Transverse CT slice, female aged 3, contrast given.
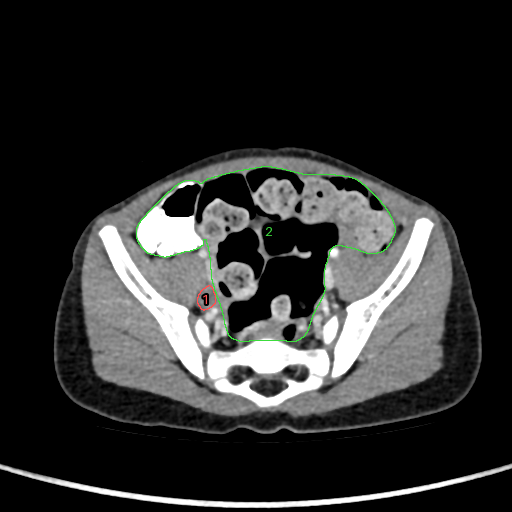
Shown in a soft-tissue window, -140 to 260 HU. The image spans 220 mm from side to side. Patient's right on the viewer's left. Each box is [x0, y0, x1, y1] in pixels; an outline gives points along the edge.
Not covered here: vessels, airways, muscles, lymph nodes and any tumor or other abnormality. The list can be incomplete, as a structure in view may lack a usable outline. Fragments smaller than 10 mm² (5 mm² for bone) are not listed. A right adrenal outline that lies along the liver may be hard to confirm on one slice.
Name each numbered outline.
1: gonad
2: large bowel
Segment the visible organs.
Large bowel: outline 261,166 303,174 355,178 381,201 395,226 391,242 381,252 366,253 341,245 330,250 324,270 323,296 307,332 296,341 239,341 228,335 211,279 205,239 203,245 196,249 163,257 147,253 136,238 140,220 178,183 184,180 201,183 221,174
Gonad: [197, 285, 215, 310]
Bone: outline 423,218 430,222 431,230 421,260 407,284 380,314 349,367 339,375 326,374 313,389 268,406 223,391 208,375 198,376 185,366 155,317 116,272 100,235 103,228 113,227 145,280 162,297 186,309 192,328 199,322 206,326 209,340 200,349 204,363 213,353 234,352 258,341 280,342 306,352 320,350 331,357 335,344 325,339 325,325 334,319 342,326 348,307 373,293 385,281 402,256 415,224 with a hole 291,363 305,365 309,370 308,377 302,382 290,382 282,392 272,397 256,393 247,383 231,384 226,378 227,370 234,364 273,373
Body surface (skin): outline 238,148 307,148 322,152 428,202 447,219 459,244 481,326 479,369 471,388 460,401 432,415 365,429 331,433 265,435 237,432 210,435 121,423 89,411 68,395 60,384 54,365 54,324 74,250 86,227 101,212 141,188 201,158